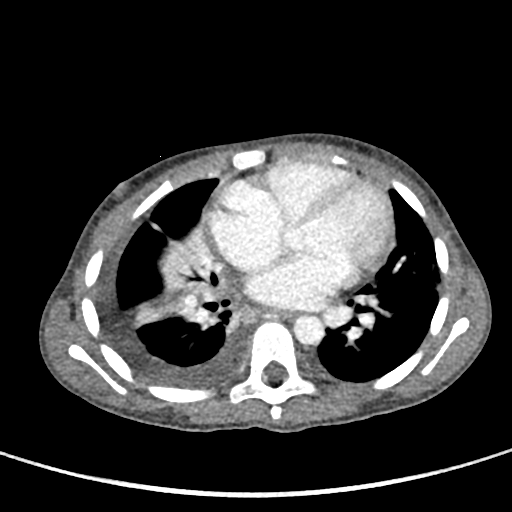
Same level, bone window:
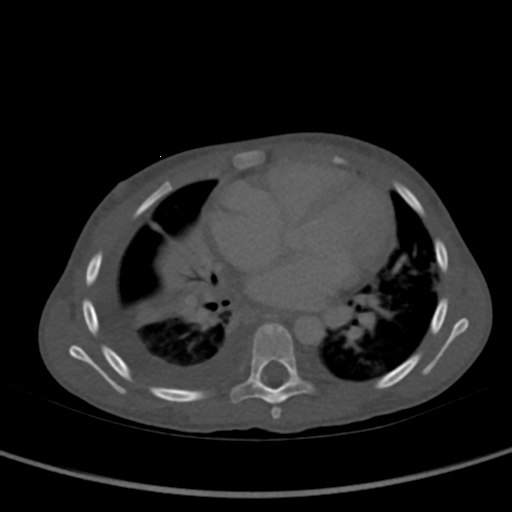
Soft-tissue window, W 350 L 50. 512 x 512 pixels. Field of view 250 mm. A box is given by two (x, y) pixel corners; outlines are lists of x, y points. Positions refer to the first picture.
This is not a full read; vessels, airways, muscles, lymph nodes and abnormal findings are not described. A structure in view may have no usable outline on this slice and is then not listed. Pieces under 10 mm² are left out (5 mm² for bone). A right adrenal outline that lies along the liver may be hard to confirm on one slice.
Pediatric CT, axial slice, female aged 5, contrast given.
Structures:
[{"structure": "right nipple region", "location": ["(112, 183)-(128, 198)"]},
{"structure": "right lung", "location": ["outline (146, 224) (163, 237) (163, 243) (159, 247) (153, 261) (153, 267) (159, 278) (159, 287) (150, 296) (126, 306) (122, 304) (118, 291) (120, 263) (131, 240) (138, 230)", "outline (174, 318) (189, 324) (192, 330) (199, 332) (206, 332) (214, 326) (221, 325) (223, 328) (223, 339) (217, 350) (207, 359) (187, 365) (170, 361) (166, 357) (153, 353) (149, 349) (149, 342) (142, 338) (139, 330) (150, 324)", "outline (202, 180) (213, 180) (215, 185) (201, 206) (197, 219) (181, 234) (176, 236) (170, 235) (153, 220) (153, 212) (167, 196) (179, 188)"], "area": "17.0 cm²"},
{"structure": "heart", "location": ["outline (284, 161) (320, 163) (357, 174) (385, 192) (393, 215) (394, 242) (383, 264) (369, 278) (349, 287) (327, 307) (317, 311) (269, 305) (251, 299) (232, 271) (214, 254) (206, 237) (208, 206) (226, 180) (250, 168)"], "area": "52.3 cm²"},
{"structure": "spinal canal", "location": ["(264, 363)-(282, 382)"]},
{"structure": "esophagus", "location": ["(268, 307)-(289, 318)"]},
{"structure": "left lung", "location": ["outline (393, 192) (420, 218) (431, 239) (434, 260) (429, 264) (429, 270) (437, 274) (431, 288) (437, 295) (437, 302) (419, 344) (398, 365) (362, 381) (343, 379) (336, 376) (320, 356) (328, 333) (333, 332) (334, 339) (342, 337) (344, 348) (361, 352) (358, 342) (366, 333) (374, 334) (378, 319) (390, 320) (396, 313) (383, 303) (378, 290) (379, 274) (398, 247) with a hole (403, 253) (408, 255) (410, 264) (389, 278) (385, 272)"], "area": "20.7 cm²"},
{"structure": "bones", "location": ["outline (72, 345) (79, 346) (112, 380) (125, 390) (125, 393) (120, 393) (117, 391) (88, 363) (71, 356) (68, 350)", "(82, 299)-(98, 335)", "(85, 251)-(102, 285)", "outline (102, 345) (105, 345) (113, 350) (124, 361) (130, 372) (130, 381) (122, 377) (107, 362) (101, 350)", "outline (166, 181) (170, 183) (172, 188) (157, 199) (148, 208) (136, 217) (134, 217) (133, 215) (135, 211) (142, 202)", "(149, 387)-(206, 402)", "outline (266, 323) (276, 323) (287, 330) (291, 336) (297, 374) (303, 381) (309, 383) (313, 390) (291, 395) (274, 404) (258, 397) (247, 397) (235, 403) (231, 400) (230, 393) (234, 387) (245, 382) (250, 376) (254, 335) with a hole (272, 359) (283, 364) (289, 373) (288, 379) (278, 388) (271, 388) (260, 379) (262, 369)", "(234, 150)-(262, 168)", "(271, 406)-(281, 418)", "(332, 156)-(345, 163)", "outline (418, 353) (421, 353) (418, 362) (398, 382) (386, 388) (375, 387) (375, 384) (378, 380)", "outline (395, 181) (405, 186) (417, 198) (423, 208) (424, 215) (420, 214) (413, 208) (398, 192) (393, 184)", "outline (464, 317) (468, 321) (467, 328) (451, 341) (429, 372) (426, 374) (422, 373) (422, 370) (436, 356) (441, 347) (445, 343) (452, 330) (453, 325) (459, 319)", "(431, 298)-(448, 334)", "(435, 239)-(448, 272)"]},
{"structure": "skin surface", "location": ["outline (291, 133) (328, 133) (367, 142) (403, 160) (432, 188) (477, 264) (489, 294) (489, 332) (468, 368) (444, 390) (411, 407) (353, 423) (290, 433) (258, 429) (191, 432) (157, 427) (104, 411) (64, 387) (43, 359) (39, 343) (40, 322) (83, 228) (103, 199) (124, 180) (170, 156) (206, 146)"]}]